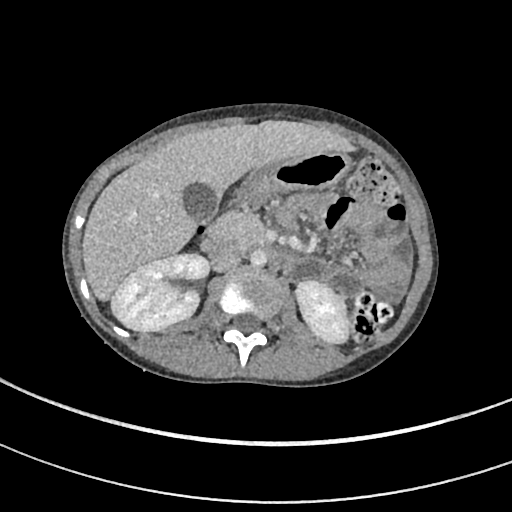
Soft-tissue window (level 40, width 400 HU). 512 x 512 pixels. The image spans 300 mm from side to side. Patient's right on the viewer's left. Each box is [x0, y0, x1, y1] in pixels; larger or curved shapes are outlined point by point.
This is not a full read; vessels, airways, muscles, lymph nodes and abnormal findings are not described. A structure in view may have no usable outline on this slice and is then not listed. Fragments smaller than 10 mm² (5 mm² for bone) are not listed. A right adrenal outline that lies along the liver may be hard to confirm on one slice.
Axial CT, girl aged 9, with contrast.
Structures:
Spinal canal: [233, 314, 260, 333]
Liver: outline 266,120 318,126 338,134 353,147 351,150 310,152 264,163 242,174 221,195 205,179 186,181 179,190 178,202 182,212 194,224 189,238 175,251 147,259 132,268 105,300 98,299 85,269 83,237 94,205 105,188 171,138 197,130 256,124; about 59.5 cm² on this slice
Gallbladder: [182, 181, 218, 222]; about 4.2 cm² on this slice
Stomach: outline 315,153 343,153 351,159 352,163 336,181 324,189 298,189 273,195 258,209 247,206 239,199 240,184 250,172 268,164; about 12.5 cm² on this slice
Pancreas: [209, 210, 264, 241]; about 4.1 cm² on this slice
Duodenum: [200, 236, 247, 253]; [229, 191, 242, 209]; [267, 249, 291, 268]; about 3.9 cm² on this slice
Small intestine: outline 329,191 354,197 367,195 385,209 400,202 405,205 413,268 407,291 398,304 379,297 370,287 345,296 313,277 294,282 288,279 285,271 292,268 296,254 322,256 340,267 358,268 365,263 352,242 329,239 308,214 301,212 297,215 298,226 294,231 280,224 274,215 276,207 289,194; about 33.2 cm² on this slice
Large intestine: [195, 224, 207, 237]; [345, 152, 401, 206]; [350, 290, 394, 343]; about 12.6 cm² on this slice
Right kidney: outline 179,254 197,254 209,263 206,275 174,281 180,290 191,287 199,293 199,303 194,313 185,321 155,331 135,330 116,319 111,310 111,298 124,279 147,263; about 18.2 cm² on this slice
Left kidney: [296, 280, 349, 343]; about 8.2 cm² on this slice
Skeleton: [76, 216, 83, 227]; [81, 280, 88, 297]; [114, 327, 127, 336]; outline 232,284 235,285 235,288 238,291 239,295 250,305 242,311 236,313 230,313 224,310 221,303 222,297 226,289; outline 233,329 237,330 245,337 255,332 259,332 266,339 264,344 256,344 250,350 244,364 242,364 240,360 238,347 233,342 226,341 224,339 224,334 227,331
Outer skin contour: outline 262,102 304,104 338,112 373,129 402,156 423,192 437,241 437,276 427,309 410,336 386,359 361,375 329,385 278,387 257,383 188,383 146,371 105,343 84,319 72,298 62,259 64,225 72,202 99,164 159,124 207,108